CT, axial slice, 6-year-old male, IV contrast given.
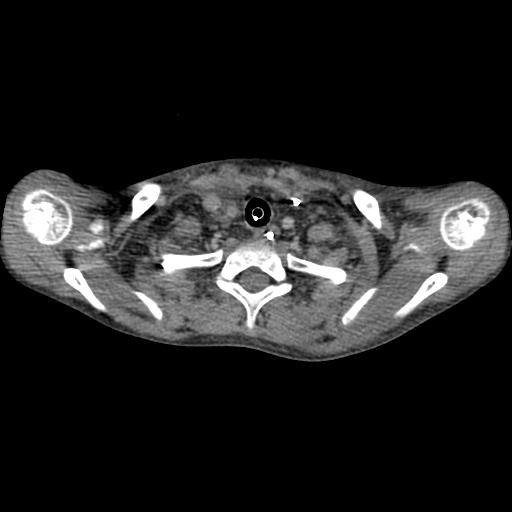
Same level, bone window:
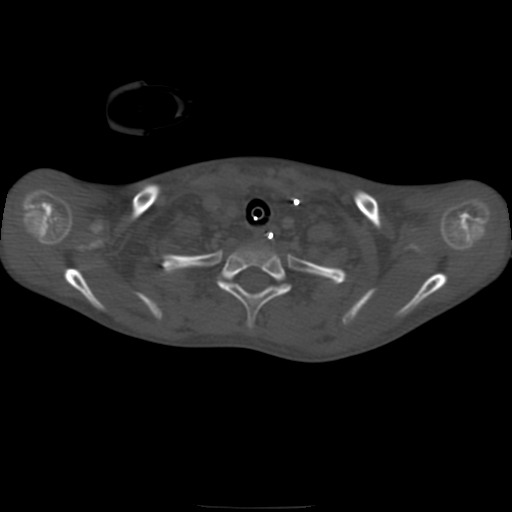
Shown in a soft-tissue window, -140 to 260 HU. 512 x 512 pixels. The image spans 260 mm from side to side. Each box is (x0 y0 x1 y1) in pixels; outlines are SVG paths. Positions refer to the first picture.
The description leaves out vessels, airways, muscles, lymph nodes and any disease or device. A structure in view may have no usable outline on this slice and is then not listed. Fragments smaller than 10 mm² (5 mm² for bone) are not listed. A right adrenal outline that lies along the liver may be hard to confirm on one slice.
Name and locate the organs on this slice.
Spinal canal: (240 268 267 291)
Esophagus: (253 224 279 241)
Bones: (22 190 71 244); outline M67 268H75L79 270L94 296L104 307L103 309L93 305L80 291L70 285L65 280L64 270Z; (88 240 101 247); outline M146 184H154L159 187L158 197L146 210L134 219H132V200L134 196Z; outline M136 292L142 293L156 304L161 311L160 318L156 317L151 312L144 302L135 293Z; outline M219 250H221L222 252L221 259L217 263L212 265L184 267L176 269L170 273L166 272L162 265L164 260L163 256L166 254L201 255L213 253Z; outline M248 249L253 251L265 250L276 254L285 273L284 277L277 280L259 266L250 265L238 272L230 280L231 282L238 284L250 294L260 292L269 286H279L281 284H289L291 286L288 291L268 300L257 310L251 327L247 324L248 312L246 307L235 296L217 284L227 258L236 251Z; outline M288 254L300 260L309 261L318 265L339 268L345 273V280L338 284H335L327 277L290 267L288 265L287 259Z; outline M373 288V293L359 309L355 316L344 323L342 320L344 315L368 290Z; outline M357 191L365 192L376 200L378 204L381 222L379 227L375 226L360 211L356 205L354 201V195Z; outline M435 273L444 274L447 277L446 282L439 289L425 297L406 313L397 314V312L414 296L422 284Z; (440 200 489 249)
Skin surface: outline M226 158L290 160L394 185L455 181L483 184L492 189L510 211V263L480 290L406 333L377 347L324 361L294 360L242 347L180 346L135 337L29 289L1 268V210L15 184L32 172L53 170L86 182L121 185L184 166Z